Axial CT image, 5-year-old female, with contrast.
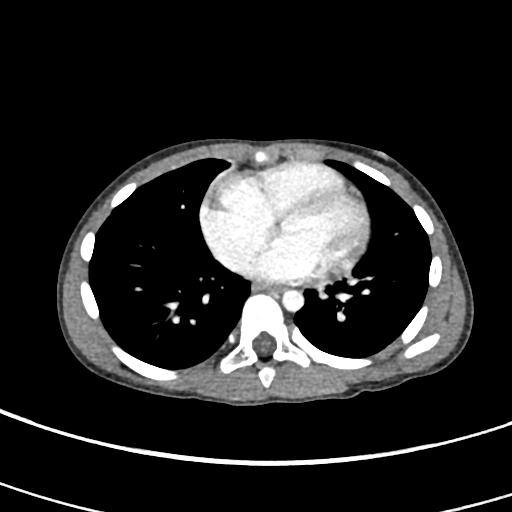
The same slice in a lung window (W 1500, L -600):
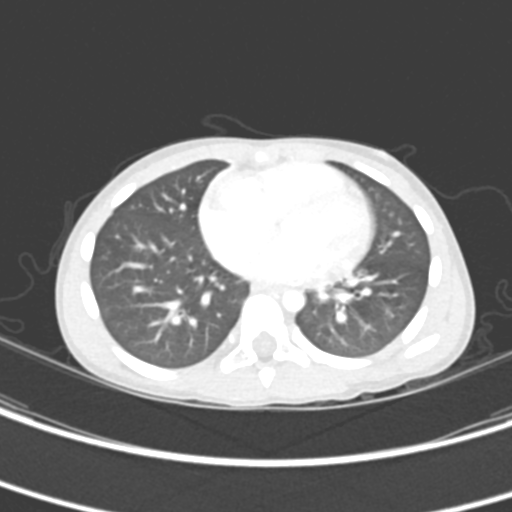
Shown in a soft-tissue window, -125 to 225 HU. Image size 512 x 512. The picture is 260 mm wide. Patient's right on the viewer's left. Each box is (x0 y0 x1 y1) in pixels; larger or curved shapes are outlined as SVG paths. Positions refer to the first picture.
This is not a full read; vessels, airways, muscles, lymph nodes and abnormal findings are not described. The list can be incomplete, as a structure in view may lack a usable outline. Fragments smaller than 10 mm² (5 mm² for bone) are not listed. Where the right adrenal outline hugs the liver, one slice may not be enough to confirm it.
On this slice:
The spinal canal is at (254 339 274 355). Right lung at outline M199 160H222L227 164L209 182L199 202L197 223L201 237L213 259L248 283L249 292L241 304L235 324L212 353L185 367H161L129 353L110 334L92 290L90 261L96 235L116 208L145 184Z with a hole M128 261L142 263L144 267L125 266Z with a hole M205 291L212 295L210 302L203 306L199 300Z with a hole M173 299L181 302L179 309L186 314L182 321L176 326L169 323L151 326L168 311L152 304Z. The left lung is at outline M336 162L346 164L382 184L404 202L415 215L429 245L427 288L419 308L388 343L374 353L360 357L337 355L317 347L295 321L306 304V294L312 292L321 302L335 301V320L343 324L348 317L346 305L372 292L369 287L360 289L356 294L350 289L370 282L377 275L355 270L372 243L374 214L363 191L353 179L333 165Z. The heart is at outline M290 161L314 162L331 168L359 192L367 209L369 231L361 256L343 277L325 285L299 287L240 275L217 259L202 229L200 212L204 198L223 178L238 171H261Z. Thymus: (210 170 233 187). Esophagus: (252 282 280 298). The nipple region of the left breast is at (373 150 389 160). Skeleton at (80 233 94 260); outline M84 282L89 286L97 306L98 312L97 316L94 318L86 311L83 304L81 296V285Z; (111 183 135 206); outline M115 347L142 362L173 372L175 377L172 379L158 380L142 375L124 363L116 355L113 350V348Z; outline M257 295L269 296L277 304L281 311L282 323L287 330V338L296 348L302 349L292 338L295 328L309 343L322 352L343 358L364 359L369 363L353 369L336 368L314 360L308 353L305 355L309 363L305 367L291 359L278 360L273 356L277 347L276 339L267 331L262 330L251 341V347L257 359L249 365L224 372L220 367L222 361L240 343L242 316L246 302Z; (256 152 265 161); (259 367 274 386); (355 162 389 184); outline M424 307L427 309V312L422 326L408 342H404L402 334L419 311Z; (405 334 439 357); (414 206 433 233); (429 257 441 286). The outer skin contour is at outline M295 138L345 142L378 150L401 164L429 192L457 244L472 292L471 329L459 354L439 371L389 389L343 399L256 407H232L152 395L113 383L83 365L68 346L60 326L57 281L68 240L100 193L138 161L177 144L210 139Z.